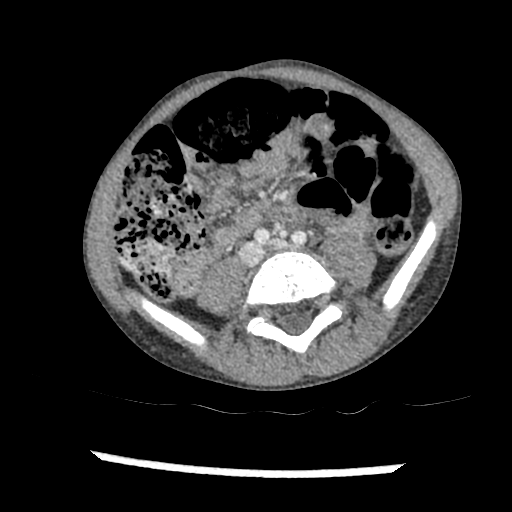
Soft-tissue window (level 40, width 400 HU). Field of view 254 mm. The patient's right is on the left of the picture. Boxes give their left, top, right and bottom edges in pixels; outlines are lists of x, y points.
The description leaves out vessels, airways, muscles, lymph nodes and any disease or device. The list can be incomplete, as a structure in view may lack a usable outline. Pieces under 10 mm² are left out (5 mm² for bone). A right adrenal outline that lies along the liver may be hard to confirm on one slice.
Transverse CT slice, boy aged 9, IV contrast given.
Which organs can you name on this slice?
Small intestine and large intestine.
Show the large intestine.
Outline (240, 75) (268, 78) (282, 84) (291, 98) (291, 119) (247, 159) (190, 169) (205, 206) (207, 238) (201, 249) (172, 273) (177, 299) (162, 303) (143, 292) (129, 273) (118, 265) (112, 253) (109, 222) (118, 179) (131, 150) (147, 130) (201, 92); outline (323, 176) (334, 178) (344, 189) (353, 205) (353, 211) (350, 216) (341, 222) (328, 224) (316, 221) (309, 216) (297, 202) (297, 192) (300, 186) (308, 180); outline (381, 142) (397, 146) (409, 159) (417, 177) (412, 216) (413, 239) (404, 252) (394, 256) (377, 251) (369, 233) (368, 202) (378, 176) (375, 147).
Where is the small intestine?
Outline (300, 85) (353, 94) (374, 109) (391, 129) (392, 139) (379, 141) (374, 146) (377, 174) (367, 197) (369, 241) (344, 233) (330, 234) (331, 225) (340, 224) (353, 214) (354, 204) (342, 184) (332, 175) (313, 177) (302, 182) (295, 191) (295, 201) (307, 216) (303, 227) (291, 230) (283, 220) (257, 226) (209, 268) (195, 296) (183, 300) (176, 291) (174, 272) (202, 250) (209, 236) (206, 205) (192, 168) (206, 170) (218, 164) (234, 164) (249, 159) (290, 123) (293, 104) (289, 90).
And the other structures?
- Bones: outline (143, 300) (150, 302) (160, 309) (185, 322) (203, 338) (203, 342) (201, 344) (191, 342) (155, 319) (143, 307); outline (284, 252) (302, 253) (314, 259) (334, 281) (331, 288) (313, 297) (303, 297) (297, 301) (271, 304) (249, 303) (247, 300) (252, 282) (262, 264); outline (330, 305) (337, 307) (341, 311) (341, 315) (336, 320) (322, 328) (311, 340) (303, 352) (296, 351) (274, 339) (256, 335) (247, 329) (247, 326) (252, 319) (261, 317) (266, 323) (280, 329) (286, 334) (298, 336) (302, 334) (311, 325) (314, 319); outline (431, 221) (435, 226) (435, 237) (413, 271) (399, 300) (392, 307) (388, 308) (384, 302) (384, 296) (393, 279) (413, 251) (424, 229)
- Skin surface: outline (274, 60) (299, 60) (326, 68) (418, 123) (441, 146) (455, 169) (461, 193) (461, 214) (455, 258) (447, 283) (434, 307) (411, 333) (373, 362) (344, 377) (304, 388) (263, 391) (184, 373) (138, 347) (111, 318) (90, 284) (83, 257) (83, 232) (90, 199) (103, 170) (165, 95) (194, 78) (235, 74)